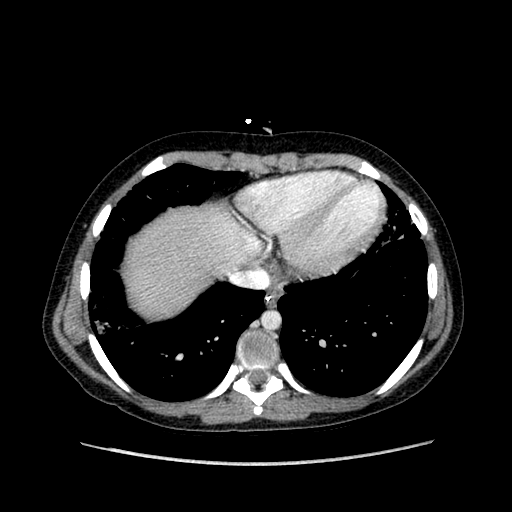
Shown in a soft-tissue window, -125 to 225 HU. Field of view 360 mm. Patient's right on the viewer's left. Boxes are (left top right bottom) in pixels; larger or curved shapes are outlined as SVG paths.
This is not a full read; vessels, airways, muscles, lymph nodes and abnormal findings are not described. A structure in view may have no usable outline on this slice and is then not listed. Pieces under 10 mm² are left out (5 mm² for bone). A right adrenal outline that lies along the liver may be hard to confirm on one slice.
Pediatric CT, axial slice, 13 y, female, IV and oral contrast given.
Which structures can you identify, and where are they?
[{"structure": "spinal canal", "location": ["outline M255 370H261L265 372L267 376L266 381L261 385H253L249 381V374Z"]},
{"structure": "right lung", "location": ["outline M174 164L239 172L241 176L214 190L199 203L165 207L129 234L123 242L121 258L115 268L126 307L143 324L165 322L182 314L201 295L224 282L262 291L263 310L237 338L231 363L213 388L190 399L164 401L133 388L104 351L98 337L106 332L109 324L90 316V268L96 245L112 210L135 185Z with a hole M179 352L184 357L177 361L174 358Z"]},
{"structure": "left lung", "location": ["outline M383 187L399 200L409 215L408 223L416 228L417 238L425 250V319L405 356L378 385L357 395H328L302 382L284 357L280 346L283 322L278 301L287 293L288 287L335 276L376 243L382 248L404 238L403 233L394 237L396 225L392 221L398 210L390 207Z with a hole M320 337L327 343L324 349L317 344Z"]},
{"structure": "heart", "location": ["outline M316 169L346 170L371 179L385 197V219L370 245L335 271L305 279L284 277L263 267L250 255L236 227L230 198L239 189L263 178Z"]},
{"structure": "esophagus", "location": ["(264 289 277 306)"]},
{"structure": "liver", "location": ["outline M213 203L226 209L248 261L216 278L175 315L155 321L140 318L128 301L122 280V260L129 240L164 212Z"]},
{"structure": "skeleton", "location": ["outline M85 263L87 264L89 269V291L87 295L83 298L79 289V280L81 267Z", "outline M91 335L96 339L117 376L127 387V390L122 388L111 378L96 358L90 345L89 337Z", "outline M107 205L110 207L109 214L102 228L95 235L92 229L93 224L100 212Z", "outline M158 157L162 158V163L165 167L146 175L143 174V170Z", "outline M233 365H235L238 368V372L234 376L229 385L219 395L210 397L209 396L222 383L231 366Z", "outline M272 376L281 380L282 387L270 394L263 401L260 405L262 409L261 412L259 414H256L253 410L256 405L245 394L235 390L233 388V385L240 378L246 377L251 391L262 392L265 389L266 384L269 381V378Z", "outline M280 364H284L287 367L292 379L305 391L301 392L289 383L278 369V366Z", "(359 162 378 178)", "outline M419 341H421V346L412 364L391 387L379 393L378 392L382 386Z", "outline M410 204H413L424 217L427 224V230L425 233H422L412 220L409 211Z", "outline M431 264L435 266L437 273V291L433 297L428 293V269Z"]},
{"structure": "outer skin contour", "location": ["outline M198 130H317L346 134L379 148L416 180L447 228L463 290V321L457 342L440 370L419 392L379 413L327 427L262 432L180 431L148 423L95 399L56 360L44 338V307L60 252L83 204L99 182L140 147L164 136Z"]}]